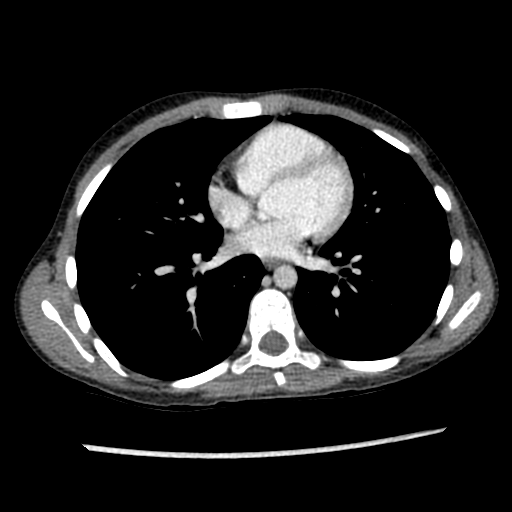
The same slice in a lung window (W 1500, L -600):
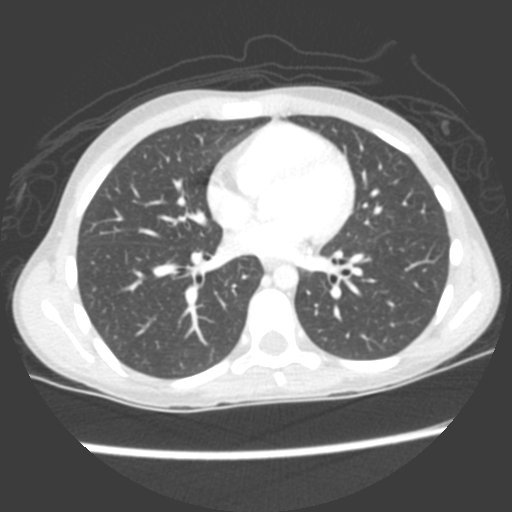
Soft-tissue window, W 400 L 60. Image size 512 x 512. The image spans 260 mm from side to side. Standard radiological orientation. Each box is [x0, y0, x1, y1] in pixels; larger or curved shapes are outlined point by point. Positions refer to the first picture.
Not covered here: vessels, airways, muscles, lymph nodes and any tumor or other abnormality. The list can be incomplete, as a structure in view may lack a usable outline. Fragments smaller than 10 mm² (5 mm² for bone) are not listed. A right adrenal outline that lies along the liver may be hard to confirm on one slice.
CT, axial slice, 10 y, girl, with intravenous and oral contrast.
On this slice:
Spinal canal: [260, 332, 285, 355]
Right lung: outline 258,116 267,116 269,120 219,160 207,184 207,204 211,216 221,227 221,240 208,259 200,251 194,251 191,254 192,265 188,267 193,277 197,274 202,276 238,256 249,254 257,257 263,274 249,300 241,335 228,355 198,373 162,379 136,371 112,352 82,304 76,265 82,216 110,171 138,142 153,132 199,118 239,120 with a hole 198,211 206,217 203,224 189,218 183,222 178,219 181,215 with a hole 165,263 173,263 176,272 157,276 153,269 with a hole 195,282 199,286 196,312 202,341 189,330 191,316 185,313 185,291; 83.2 cm²
Left lung: outline 293,114 341,118 403,152 417,166 443,209 450,239 447,281 429,324 394,355 379,359 337,357 315,345 298,320 294,294 300,269 333,274 338,282 343,280 357,293 357,288 341,273 347,269 359,276 362,270 356,265 364,257 356,253 341,265 333,262 333,258 342,257 341,251 335,251 330,257 320,253 352,212 354,179 346,156 318,133 286,119 with a hole 336,282 341,292 338,298 330,293; 61.3 cm²
Heart: outline 272,122 296,126 325,140 344,159 352,182 352,202 345,218 324,242 296,261 232,250 208,197 212,177 225,157; 38.5 cm²
Esophagus: [264, 258, 288, 270]
Bones: outline 45,300 49,302 56,310 63,325 76,339 82,348 93,357 92,361 88,361 80,353 63,327 57,322 50,319 44,313 42,309 42,302; [65, 258, 76, 287]; [74, 305, 89, 331]; outline 107,166 109,167 109,169 105,176 83,210 79,213 77,210 77,206 82,194 96,175; outline 95,340 100,340 110,351 116,359 119,368 124,375 121,375 114,370 98,353 94,344; outline 219,364 227,365 225,371 203,383 187,388 177,387 174,385 179,380 195,376; [224, 102, 260, 117]; outline 265,290 278,292 287,299 291,309 295,345 301,352 314,354 318,357 319,363 316,367 310,368 302,363 292,361 286,365 275,367 255,363 240,373 233,371 234,361 250,350 252,344 249,327 251,305 254,298 with a hole 271,327 280,332 289,343 289,347 278,356 265,354 257,346 260,338; [274, 372, 285, 384]; [346, 358, 397, 371]; outline 376,130 380,130 392,136 403,143 408,148 408,150 404,151 396,147 378,135 375,131; [435, 186, 450, 209]; [437, 286, 453, 321]; [450, 240, 462, 263]; outline 476,292 479,293 479,300 477,304 456,327 451,327 451,320 470,297
Skin surface: outline 299,87 337,90 376,104 410,125 429,145 471,212 495,267 497,303 483,330 460,351 407,381 374,391 345,392 292,401 229,403 206,408 150,408 114,397 48,366 31,349 18,327 14,310 16,288 56,217 74,171 93,143 125,115 170,94 186,91 256,92